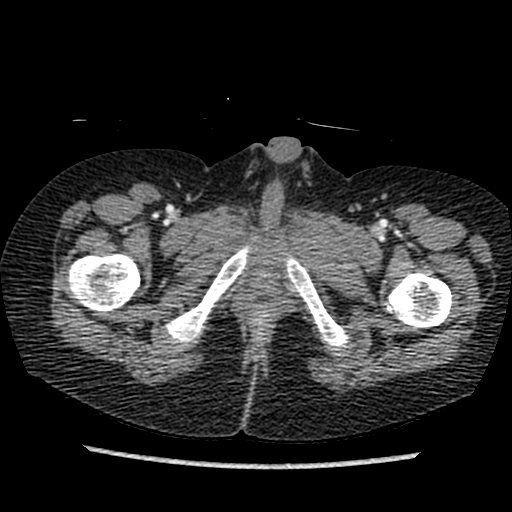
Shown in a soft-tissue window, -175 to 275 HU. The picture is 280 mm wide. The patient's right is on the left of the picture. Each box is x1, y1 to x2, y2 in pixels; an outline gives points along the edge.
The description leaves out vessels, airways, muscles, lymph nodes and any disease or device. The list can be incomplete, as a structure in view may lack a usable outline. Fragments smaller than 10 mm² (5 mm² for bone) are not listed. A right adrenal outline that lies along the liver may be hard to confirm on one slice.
Axial CT, 10-year-old boy, IV contrast given.
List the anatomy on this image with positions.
Right proximal femur at outline [114, 254, 127, 257, 136, 266, 139, 275, 137, 291, 125, 303, 108, 311, 98, 311, 86, 307, 79, 301, 70, 287, 69, 271, 72, 264, 83, 257, 102, 257]. Left proximal femur at outline [413, 273, 440, 280, 449, 288, 451, 294, 449, 310, 445, 318, 436, 325, 416, 327, 406, 324, 397, 318, 386, 306, 388, 296, 407, 276]. Other bones at outline [246, 247, 245, 264, 241, 272, 213, 303, 205, 320, 201, 324, 202, 327, 199, 330, 197, 337, 192, 341, 177, 341, 178, 338, 168, 332, 166, 325, 195, 308, 202, 301, 224, 264, 232, 256]; outline [290, 259, 299, 262, 304, 268, 324, 309, 334, 322, 342, 327, 343, 333, 347, 337, 346, 341, 341, 345, 331, 345, 320, 333, 313, 314, 304, 298, 300, 295, 300, 292, 295, 287, 295, 283, 291, 279, 292, 276, 287, 270, 288, 260]. The skin surface is at outline [277, 137, 300, 141, 342, 172, 397, 165, 453, 174, 486, 189, 510, 214, 510, 299, 489, 359, 477, 383, 464, 399, 419, 419, 338, 441, 285, 444, 248, 436, 194, 440, 159, 435, 110, 419, 62, 396, 31, 373, 22, 359, 1, 298, 0, 256, 1, 245, 41, 188, 66, 168, 107, 152, 162, 148, 216, 161].